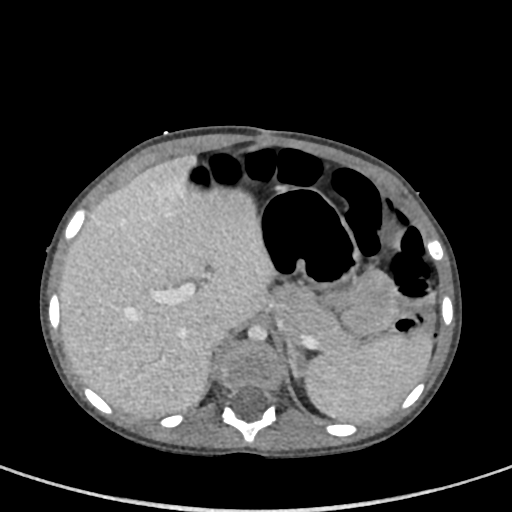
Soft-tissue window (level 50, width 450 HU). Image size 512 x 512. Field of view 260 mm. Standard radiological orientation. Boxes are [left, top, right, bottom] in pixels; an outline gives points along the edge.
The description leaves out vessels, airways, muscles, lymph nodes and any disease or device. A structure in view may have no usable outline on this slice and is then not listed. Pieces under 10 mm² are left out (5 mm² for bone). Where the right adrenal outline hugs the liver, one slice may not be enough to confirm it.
Axial CT image, girl, 6 years old, contrast given.
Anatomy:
| Structure | Location |
|---|---|
| Spinal canal | outline 247,385 253,385 258,387 265,396 265,404 263,408 260,411 252,414 240,413 235,409 232,402 234,393 239,388 |
| Liver | outline 187,155 195,157 185,177 192,188 238,188 252,196 257,238 271,282 265,306 232,328 209,350 205,390 193,405 165,415 136,415 118,409 98,395 71,365 63,341 62,277 74,243 101,202 144,171 |
| Spleen | outline 419,332 425,332 431,342 426,369 407,397 392,411 365,421 346,422 330,417 310,401 304,379 310,359 319,355 344,354 383,336 406,338 |
| Stomach | outline 292,188 311,188 321,192 343,219 359,254 358,267 345,282 332,287 317,287 306,281 300,271 280,276 271,267 258,232 260,212 269,198 |
| Pancreas | outline 286,284 296,284 309,292 318,304 333,312 341,327 358,339 360,343 353,349 341,353 324,353 318,350 318,342 312,335 295,336 288,332 281,318 272,311 270,299 275,288 |
| Small intestine | outline 372,268 379,268 390,275 414,272 428,279 431,288 424,297 401,304 387,328 358,336 342,324 333,309 323,305 318,299 321,293 346,286 |
| Large intestine | outline 283,145 295,146 319,156 326,167 323,177 311,186 259,183 246,179 236,185 203,188 196,187 188,181 190,169 214,151 229,150 240,154 259,147; outline 340,165 353,167 372,179 417,225 425,242 430,276 425,277 413,270 390,273 362,256 344,216 344,205 332,191 328,180 329,172; outline 433,292 435,294 435,320 438,332 435,341 433,341 431,334 423,329 409,335 395,335 391,333 390,330 392,324 398,315 401,306 422,300 |
| Left adrenal gland | outline 285,337 288,337 290,339 293,345 302,353 304,357 304,369 299,382 297,382 294,379 289,367 287,346 284,340 |
| Skeleton | [50, 297, 59, 325]; [66, 211, 83, 237]; [86, 390, 110, 412]; [162, 416, 181, 427]; outline 270,408 272,408 274,411 274,419 269,424 260,428 253,438 249,441 237,428 227,423 223,418 224,411 226,409 229,409 238,419 246,423 252,423 258,421 263,416 264,413; [328, 424, 354, 435]; [404, 385, 422, 406]; [428, 241, 442, 259]; [442, 299, 451, 322] |
| Outer skin contour | outline 231,125 325,138 377,158 394,169 416,191 449,242 461,295 461,327 455,354 444,379 426,406 406,426 380,443 343,453 287,458 248,454 200,456 161,451 130,441 93,418 68,392 52,363 40,321 40,285 48,247 73,200 109,165 150,138 188,128 |